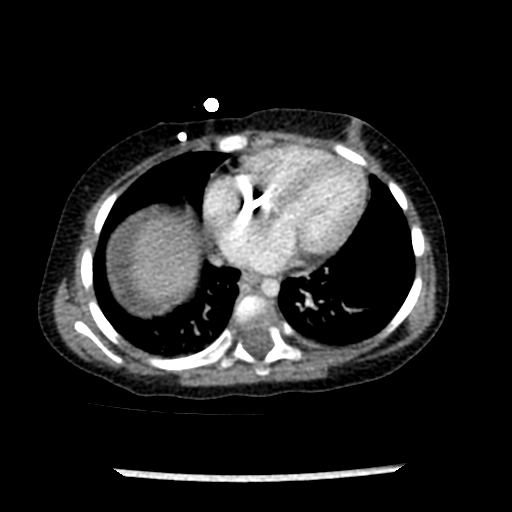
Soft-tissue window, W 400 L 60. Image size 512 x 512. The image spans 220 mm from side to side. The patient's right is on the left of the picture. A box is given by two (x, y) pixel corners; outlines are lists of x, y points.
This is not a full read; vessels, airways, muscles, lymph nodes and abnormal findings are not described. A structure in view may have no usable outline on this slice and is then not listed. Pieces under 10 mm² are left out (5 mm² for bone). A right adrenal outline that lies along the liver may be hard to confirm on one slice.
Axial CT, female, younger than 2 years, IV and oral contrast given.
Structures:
| Structure | Location |
|---|---|
| Spinal canal | (244, 330)-(272, 355) |
| Right lung | outline (203, 151) (219, 152) (226, 157) (209, 174) (197, 204) (185, 198) (150, 203) (128, 214) (105, 242) (104, 268) (109, 291) (127, 314) (142, 320) (165, 317) (191, 301) (201, 287) (207, 266) (231, 268) (238, 272) (237, 294) (231, 312) (217, 335) (206, 336) (194, 325) (171, 351) (151, 352) (126, 338) (104, 314) (94, 286) (94, 259) (112, 207) (138, 178) (176, 156); 18.5 cm² |
| Left lung | outline (372, 176) (388, 189) (405, 218) (413, 253) (413, 278) (402, 303) (378, 331) (355, 341) (333, 343) (291, 324) (280, 308) (279, 295) (282, 284) (289, 278) (308, 282) (330, 273) (368, 206) with a hole (301, 288) (327, 301) (316, 312) (301, 314) (295, 305); 20.7 cm² |
| Heart | outline (282, 142) (322, 149) (357, 165) (365, 183) (363, 211) (340, 246) (316, 265) (277, 273) (239, 268) (222, 252) (204, 221) (206, 191) (216, 170) (231, 157) (251, 148); 30.9 cm² |
| Esophagus | (242, 271)-(261, 287) |
| Left nipple region | (346, 117)-(365, 154) |
| Liver | outline (166, 215) (184, 216) (193, 223) (199, 250) (197, 270) (191, 287) (179, 299) (167, 303) (157, 301) (142, 292) (128, 273) (130, 251) (138, 230) (151, 218); 9.3 cm² |
| Bones | outline (77, 321) (82, 322) (102, 345) (112, 354) (118, 357) (121, 361) (117, 362) (112, 359) (91, 338) (79, 332) (74, 326); (80, 250)-(92, 287); (89, 302)-(117, 342); (95, 194)-(115, 232); outline (226, 330) (229, 332) (230, 335) (229, 344) (223, 351) (223, 353) (215, 361) (180, 370) (165, 369) (154, 365) (151, 362) (151, 360) (154, 359) (171, 360) (187, 357) (201, 352) (217, 340); (219, 136)-(246, 151); outline (271, 328) (277, 329) (279, 336) (283, 342) (293, 350) (299, 352) (299, 357) (281, 357) (273, 360) (268, 364) (265, 364) (263, 367) (269, 368) (270, 371) (267, 375) (262, 376) (258, 375) (254, 371) (254, 367) (256, 365) (255, 363) (251, 363) (250, 360) (245, 361) (244, 358) (235, 359) (235, 354) (238, 346) (240, 346) (250, 357) (252, 357) (258, 363) (261, 363) (274, 346) (274, 341) (271, 336) (270, 330); (236, 296)-(263, 319); (284, 324)-(290, 332); (336, 145)-(365, 164); outline (417, 278) (419, 278) (421, 281) (421, 288) (416, 302) (410, 312) (389, 331) (388, 330) (392, 326) (392, 321) (406, 300); (391, 185)-(405, 207); (412, 227)-(424, 255) |
| Skin surface | outline (278, 110) (330, 110) (360, 117) (377, 128) (414, 168) (437, 209) (445, 246) (447, 307) (432, 337) (403, 364) (366, 379) (323, 390) (243, 393) (211, 399) (134, 393) (85, 371) (62, 356) (42, 331) (38, 297) (62, 211) (76, 183) (88, 168) (114, 145) (160, 123) (211, 119) (232, 121) |